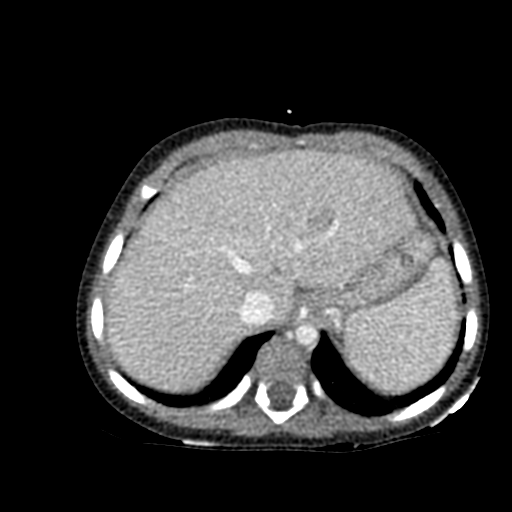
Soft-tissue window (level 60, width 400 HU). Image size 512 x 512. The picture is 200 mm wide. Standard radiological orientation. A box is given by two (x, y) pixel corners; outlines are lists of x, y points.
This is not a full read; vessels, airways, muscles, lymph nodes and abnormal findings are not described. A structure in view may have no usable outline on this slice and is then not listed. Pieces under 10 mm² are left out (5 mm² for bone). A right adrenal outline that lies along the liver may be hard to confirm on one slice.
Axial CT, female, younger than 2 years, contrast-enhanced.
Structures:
Spinal canal: (268, 380)-(293, 403)
Right lung: (149, 391)-(193, 405); outline (263, 332) (270, 332) (271, 335) (258, 350) (249, 370) (233, 389) (225, 395) (216, 398) (205, 399) (196, 396) (216, 376) (243, 340)
Left lung: outline (323, 337) (328, 340) (351, 376) (371, 395) (371, 412) (363, 413) (342, 405) (323, 387) (312, 367) (312, 356); (417, 187)-(438, 221); outline (454, 355) (455, 357) (452, 368) (445, 379) (430, 391) (421, 395) (417, 395) (420, 389) (425, 387) (440, 374)
Esophagus: (308, 291)-(333, 308)
Liver: outline (291, 149) (332, 152) (369, 163) (398, 187) (413, 212) (414, 227) (346, 284) (330, 289) (295, 287) (284, 318) (276, 324) (245, 331) (229, 348) (214, 373) (198, 387) (181, 391) (162, 390) (136, 379) (124, 368) (114, 351) (107, 327) (107, 308) (118, 268) (150, 212) (178, 183) (214, 162)
Spleen: outline (437, 257) (445, 260) (455, 299) (451, 345) (441, 364) (424, 381) (405, 391) (385, 392) (362, 374) (350, 356) (345, 341) (346, 323) (358, 310) (401, 294)
Stomach: outline (418, 230) (430, 232) (435, 238) (436, 246) (433, 255) (416, 276) (396, 291) (374, 301) (355, 306) (334, 304) (334, 290) (351, 283) (392, 248)
Bones: (91, 298)-(103, 338); (103, 234)-(122, 273); (110, 371)-(145, 403); (142, 185)-(155, 198); outline (245, 376) (249, 377) (249, 386) (235, 403) (228, 407) (220, 409) (214, 410) (211, 408) (213, 405) (218, 403) (230, 394) (239, 385); outline (261, 384) (270, 384) (266, 386) (265, 392) (269, 400) (267, 408) (273, 412) (286, 412) (293, 407) (293, 401) (297, 393) (297, 386) (295, 385) (300, 385) (304, 388) (307, 401) (300, 409) (281, 423) (276, 423) (255, 400) (258, 388); (314, 383)-(319, 393); outline (442, 387) (444, 389) (443, 392) (439, 398) (428, 408) (413, 416) (401, 420) (395, 420) (393, 418) (412, 404); (454, 242)-(471, 282); (465, 310)-(477, 349)
Skin surface: outline (223, 117) (250, 117) (294, 124) (319, 121) (379, 124) (399, 130) (419, 142) (447, 173) (465, 207) (481, 253) (490, 298) (489, 334) (476, 381) (444, 414) (415, 437) (372, 449) (339, 453) (189, 449) (179, 447) (129, 420) (109, 405) (93, 385) (77, 344) (75, 304) (82, 269) (98, 228) (124, 180) (149, 148) (184, 127)